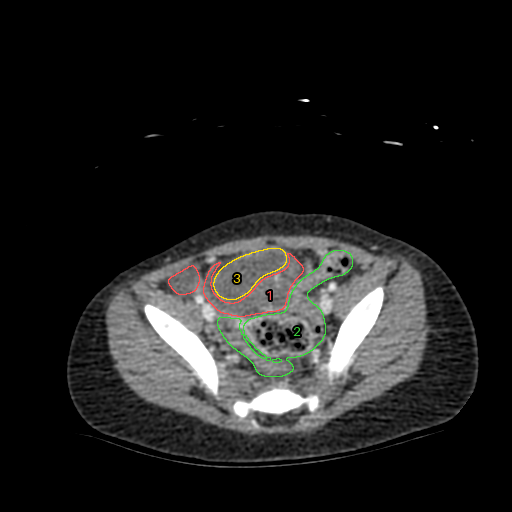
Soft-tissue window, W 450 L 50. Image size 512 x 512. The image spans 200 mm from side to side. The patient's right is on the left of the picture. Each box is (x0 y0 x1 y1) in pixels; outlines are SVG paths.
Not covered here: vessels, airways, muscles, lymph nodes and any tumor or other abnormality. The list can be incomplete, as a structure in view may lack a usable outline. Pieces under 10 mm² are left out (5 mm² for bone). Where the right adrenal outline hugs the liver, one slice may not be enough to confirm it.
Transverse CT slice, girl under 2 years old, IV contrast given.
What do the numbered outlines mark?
1: small bowel
2: large bowel
3: bladder
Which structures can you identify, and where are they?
- Small bowel: outline M191 265H193L198 272V285L196 289L190 293L178 294L171 288L168 283V279L171 276Z; outline M287 253L294 256L302 265L303 271L290 287L282 309L237 316L220 312L205 297L203 293L204 282L208 271L214 264L220 262L211 277V288L221 300L233 303L246 296L265 277L283 270L289 262Z
- Large bowel: outline M333 250L350 253L352 266L344 274L323 281L307 293L323 314L325 334L322 340L309 352L288 357L286 359L293 366L289 373L282 376L259 374L253 364L223 337L217 325L218 318H239V328L243 334V325L248 319L283 312L296 284L316 269L325 255Z
- Bladder: outline M267 248H280L285 252L286 262L282 267L261 277L247 293L236 299H226L217 294L213 282L216 274L223 266L240 256Z
- Bone: outline M148 304L165 312L198 337L210 353L217 369L218 384L216 393L203 383L189 363L155 330L144 310Z; outline M275 388L289 390L304 399L311 396H316L318 400L317 406L313 410H311L308 404L306 402H303L297 407L280 413L260 411L251 408L243 417H241L234 411L233 406L237 401L249 403L260 394Z; outline M378 287L382 289L383 299L374 324L354 350L352 360L348 365L339 373L334 372L330 376L326 366L330 361V352L341 325L353 307Z
- Body surface (skin): outline M263 210L327 213L350 218L415 246L444 270L469 311L479 355L476 384L451 419L400 443L368 453L265 468H220L185 463L104 435L84 421L70 398L66 360L76 323L91 298L117 274L141 260L213 224Z